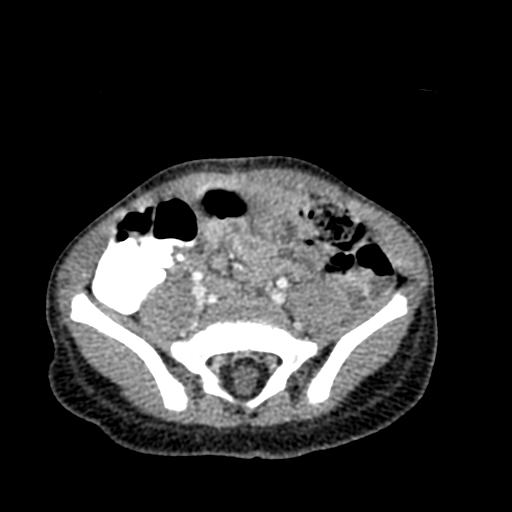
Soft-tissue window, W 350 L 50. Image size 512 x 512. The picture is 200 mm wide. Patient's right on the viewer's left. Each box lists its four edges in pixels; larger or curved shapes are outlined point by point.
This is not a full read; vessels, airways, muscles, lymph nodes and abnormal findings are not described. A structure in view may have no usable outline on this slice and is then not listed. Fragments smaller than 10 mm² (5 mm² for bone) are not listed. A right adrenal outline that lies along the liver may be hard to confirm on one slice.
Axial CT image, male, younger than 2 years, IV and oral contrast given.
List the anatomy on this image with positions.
Large intestine: outline (172, 195) (185, 198) (195, 208) (201, 226) (199, 242) (194, 247) (177, 246) (185, 259) (177, 260) (164, 269) (165, 278) (143, 297) (136, 311) (129, 315) (120, 313) (100, 301) (90, 290) (101, 254) (112, 237) (114, 224) (123, 213) (140, 211) (148, 203); outline (314, 197) (344, 204) (365, 219) (372, 235) (395, 264) (395, 279) (389, 291) (373, 297) (355, 295) (347, 291) (336, 278) (325, 278) (320, 274) (322, 262) (333, 249) (316, 240) (306, 218) (308, 206)
Small intestine: outline (225, 180) (264, 182) (309, 194) (303, 220) (312, 239) (326, 250) (316, 268) (316, 277) (296, 280) (280, 273) (269, 280) (259, 293) (244, 289) (213, 290) (206, 285) (204, 276) (209, 268) (202, 255) (205, 230) (193, 190) (203, 184)
Skeleton: outline (81, 293) (102, 313) (141, 338) (155, 351) (168, 373) (183, 387) (187, 398) (183, 409) (169, 409) (164, 405) (154, 376) (145, 362) (133, 350) (93, 326) (72, 319) (72, 300); outline (239, 321) (265, 323) (284, 330) (297, 340) (316, 345) (315, 353) (289, 374) (281, 390) (253, 407) (247, 404) (262, 392) (283, 363) (279, 355) (268, 351) (238, 349) (209, 356) (204, 365) (216, 377) (217, 385) (231, 398) (229, 400) (205, 391) (202, 377) (176, 359) (171, 352) (173, 343) (187, 342) (210, 325); outline (396, 294) (405, 298) (406, 312) (386, 322) (357, 344) (339, 367) (330, 386) (328, 396) (323, 401) (310, 402) (307, 394) (308, 388) (328, 360) (340, 339) (374, 316)
Outer skin contour: outline (256, 155) (294, 157) (328, 170) (396, 214) (420, 238) (433, 271) (438, 327) (436, 355) (427, 387) (413, 408) (388, 427) (344, 445) (298, 457) (169, 457) (122, 447) (66, 409) (50, 386) (46, 291) (54, 264) (83, 228) (154, 174) (190, 160)